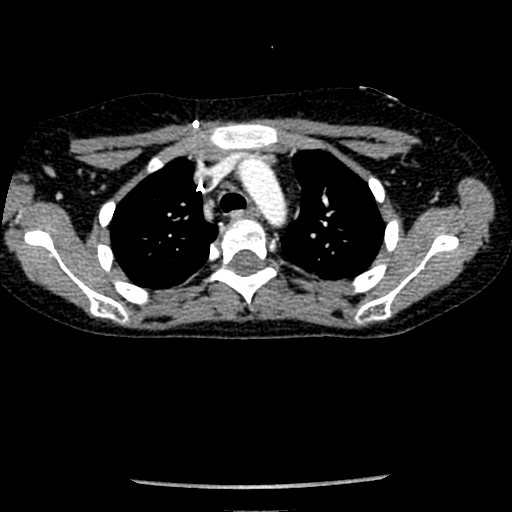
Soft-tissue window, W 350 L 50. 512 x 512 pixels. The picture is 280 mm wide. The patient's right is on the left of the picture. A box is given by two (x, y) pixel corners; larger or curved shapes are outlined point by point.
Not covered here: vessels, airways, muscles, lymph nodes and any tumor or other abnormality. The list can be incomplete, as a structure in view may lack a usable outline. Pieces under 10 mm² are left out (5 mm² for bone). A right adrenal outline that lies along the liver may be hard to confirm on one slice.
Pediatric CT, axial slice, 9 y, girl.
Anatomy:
- Vertebral canal: (232, 251)-(257, 275)
- Right lung: outline (179, 158) (191, 164) (191, 181) (201, 200) (201, 218) (214, 227) (216, 233) (207, 245) (205, 260) (194, 271) (187, 272) (181, 279) (165, 277) (166, 284) (159, 287) (140, 285) (120, 264) (114, 250) (114, 213) (143, 181) with a hole (167, 211) (174, 217) (188, 213) (190, 218) (186, 222) (171, 222) (165, 215); area 26.0 cm²
- Left lung: outline (302, 152) (322, 152) (334, 158) (355, 175) (373, 197) (383, 233) (375, 254) (357, 272) (347, 265) (332, 267) (320, 255) (310, 267) (305, 266) (284, 251) (282, 240) (300, 217) (304, 203) (304, 189) (294, 167) (295, 156) with a hole (325, 184) (330, 207) (338, 210) (328, 219) (330, 228) (322, 228) (311, 217) (321, 217) (325, 211) (319, 200) with a hole (308, 231) (320, 231) (322, 234) (311, 240) with a hole (325, 241) (332, 243) (336, 251) (334, 256) (323, 248); area 22.9 cm²
- Thymus: (261, 154)-(276, 162)
- Esophagus: (231, 206)-(260, 217)
- Bone: outline (36, 230) (45, 232) (50, 237) (54, 249) (60, 260) (78, 280) (96, 293) (117, 302) (122, 307) (127, 318) (124, 318) (118, 322) (114, 320) (114, 317) (96, 315) (92, 313) (90, 309) (90, 299) (62, 269) (56, 257) (51, 254) (47, 248) (39, 245) (32, 245) (26, 242) (24, 239) (25, 234) (29, 231); (98, 244)-(112, 270); (99, 202)-(115, 226); (115, 281)-(146, 303); (148, 158)-(162, 170); (210, 244)-(218, 258); outline (269, 267) (275, 270) (275, 275) (268, 279) (253, 292) (249, 302) (240, 292) (225, 282) (218, 279) (211, 279) (211, 277) (221, 269) (229, 270) (236, 275) (242, 277) (247, 277); (212, 125)-(276, 148); (222, 220)-(266, 263); (268, 241)-(275, 251); outline (439, 235) (453, 236) (457, 238) (458, 244) (451, 250) (442, 250) (436, 252) (425, 261) (423, 267) (393, 297) (389, 305) (390, 314) (388, 316) (379, 318) (376, 321) (372, 321) (363, 326) (357, 325) (353, 320) (353, 315) (355, 312) (368, 302) (383, 297) (395, 289) (423, 261) (434, 240); outline (378, 265) (385, 266) (382, 277) (370, 288) (364, 291) (356, 291) (356, 287) (354, 285) (355, 279) (361, 274); (369, 178)-(383, 201); (385, 221)-(398, 250)
- Body surface (skin): outline (322, 87) (363, 87) (393, 96) (454, 124) (484, 152) (497, 175) (510, 213) (511, 252) (510, 260) (483, 290) (418, 327) (388, 337) (210, 339) (129, 338) (85, 332) (34, 311) (1, 286) (1, 210) (22, 152) (35, 128) (43, 121) (138, 93) (223, 98)